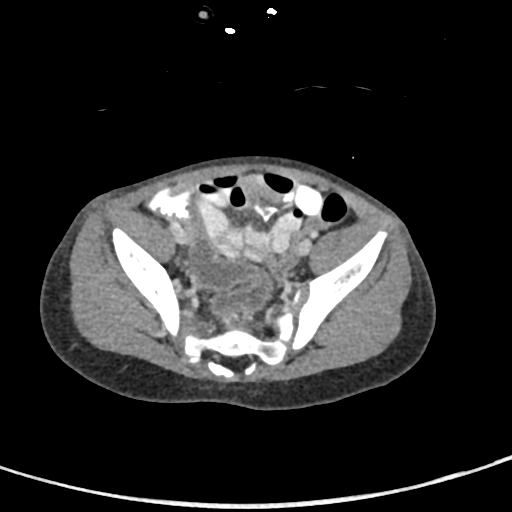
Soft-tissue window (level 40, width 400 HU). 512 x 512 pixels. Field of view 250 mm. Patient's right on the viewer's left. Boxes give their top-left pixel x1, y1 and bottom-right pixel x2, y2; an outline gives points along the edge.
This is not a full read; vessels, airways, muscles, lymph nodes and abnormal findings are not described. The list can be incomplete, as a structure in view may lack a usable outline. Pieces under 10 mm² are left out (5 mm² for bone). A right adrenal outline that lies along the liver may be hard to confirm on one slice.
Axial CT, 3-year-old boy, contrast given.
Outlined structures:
| Structure | Location |
|---|---|
| Small intestine | outline [260, 171, 291, 177, 322, 195, 318, 211, 308, 216, 303, 225, 289, 235, 287, 248, 282, 253, 268, 254, 262, 262, 216, 250, 193, 192, 187, 199, 189, 217, 185, 221, 163, 217, 144, 204, 145, 200, 166, 200, 210, 178] |
| Large intestine | x1=147 y1=184 x2=173 y2=201; outline [192, 194, 212, 247, 222, 255, 258, 266, 271, 277, 271, 296, 258, 312, 224, 321, 210, 311, 212, 292, 193, 286, 188, 265, 190, 235, 186, 226, 190, 218, 188, 201]; outline [331, 190, 339, 192, 344, 197, 348, 206, 346, 216, 336, 225, 310, 231, 298, 244, 298, 260, 296, 263, 289, 269, 285, 277, 275, 277, 266, 265, 266, 258, 271, 254, 283, 254, 288, 249, 290, 245, 290, 236, 301, 229, 309, 217, 320, 211, 324, 197] |
| Bones | outline [116, 229, 122, 231, 166, 272, 178, 307, 179, 320, 177, 330, 174, 333, 166, 327, 159, 312, 136, 287, 122, 267, 114, 246, 113, 233]; outline [287, 314, 291, 317, 292, 333, 290, 337, 283, 342, 285, 350, 280, 360, 276, 363, 269, 363, 256, 353, 231, 355, 206, 346, 200, 349, 197, 359, 193, 360, 186, 351, 186, 340, 188, 337, 199, 340, 209, 340, 232, 331, 244, 332, 261, 342, 276, 342, 280, 339, 281, 333, 279, 320]; x1=209 y1=363 x2=230 y2=376; x1=246 y1=364 x2=255 y2=373; outline [379, 232, 383, 232, 385, 236, 370, 270, 327, 313, 307, 342, 295, 348, 293, 346, 294, 336, 298, 328, 300, 312, 310, 294, 311, 282, 348, 260] |
| Skin surface | outline [232, 156, 275, 156, 318, 166, 382, 202, 405, 225, 431, 282, 435, 323, 423, 353, 402, 375, 344, 399, 298, 409, 251, 409, 219, 402, 158, 403, 134, 399, 101, 387, 77, 373, 54, 352, 40, 319, 40, 292, 48, 263, 76, 215, 91, 200, 116, 188, 196, 162] |